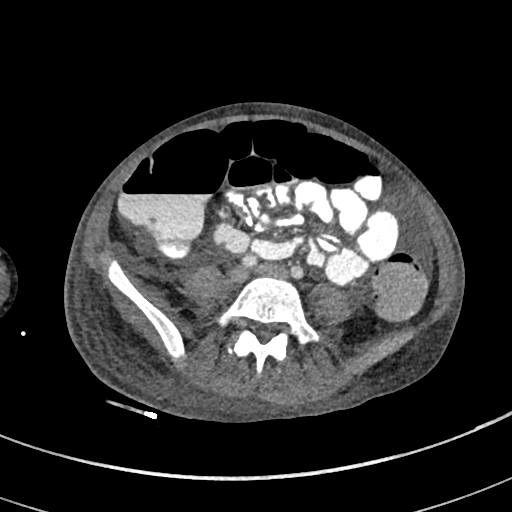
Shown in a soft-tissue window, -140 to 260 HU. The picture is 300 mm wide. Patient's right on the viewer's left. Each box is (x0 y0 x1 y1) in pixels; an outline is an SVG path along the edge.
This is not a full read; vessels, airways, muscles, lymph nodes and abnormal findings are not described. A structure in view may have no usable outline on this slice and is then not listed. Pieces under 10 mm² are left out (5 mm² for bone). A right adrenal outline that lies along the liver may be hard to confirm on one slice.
CT, axial slice, 10 y, girl, with contrast.
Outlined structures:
- Large bowel: outline M260 118L302 123L307 127L306 134H325L363 152L368 157V165L348 183L329 184L315 177H295L276 156L264 158L252 154L234 161L228 158L223 184L205 204L197 240L192 250L180 257H170L161 252L119 211L116 201L125 179L165 141L197 128H210L219 134L229 122Z; outline M397 250L410 254L423 267L429 278L427 297L420 311L412 319L402 322H392L380 317L372 306L370 291L373 270Z
- Small bowel: outline M253 156L275 159L296 180L313 179L324 185L353 183L371 161L383 175V201L397 219L396 246L373 266L367 278L346 288L330 282L319 267L306 263L310 251L308 245L300 243L288 259L265 260L250 251L239 255L205 241L200 236L209 201L222 189L231 165Z with a hole M303 211L313 213L326 224L335 223L356 240L357 246L347 248L329 233L315 237L296 234L291 240L281 242L251 237L247 233L253 230L260 234L272 227L302 224L305 220Z
- Bone: outline M114 261L136 290L174 325L179 333L183 345L182 354L176 357L169 352L159 332L149 318L134 301L112 282L109 277V268Z; outline M258 278L281 280L295 289L303 317L317 335L316 340L309 339L302 343L299 336L292 331L291 325L286 321L263 322L244 315H232L223 324L220 321L244 288Z; outline M244 331L252 333L261 344H266L272 338L281 333L285 334L287 339L285 356L282 359H278L273 355L268 354L263 361L261 370L258 371L257 359L252 351L248 352L245 355H238L234 351V346L240 335Z
- Body surface (skin): (1 251 17 314); outline M244 102L309 108L354 126L395 155L443 210L461 249L465 275L463 298L444 352L436 364L415 382L357 407L324 415L257 423H211L180 416L175 411L137 401L108 388L76 349L64 310L66 265L80 218L96 190L126 158L155 137L206 110Z